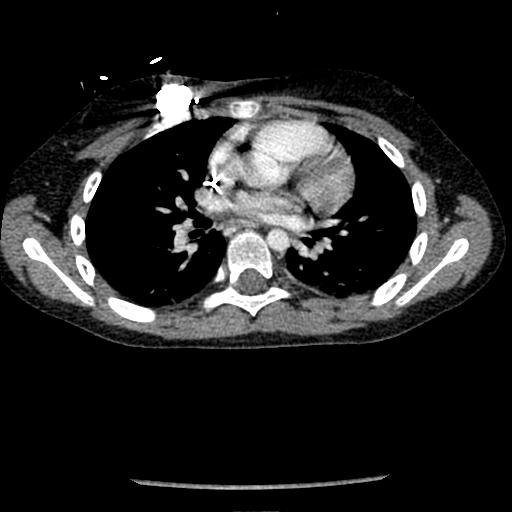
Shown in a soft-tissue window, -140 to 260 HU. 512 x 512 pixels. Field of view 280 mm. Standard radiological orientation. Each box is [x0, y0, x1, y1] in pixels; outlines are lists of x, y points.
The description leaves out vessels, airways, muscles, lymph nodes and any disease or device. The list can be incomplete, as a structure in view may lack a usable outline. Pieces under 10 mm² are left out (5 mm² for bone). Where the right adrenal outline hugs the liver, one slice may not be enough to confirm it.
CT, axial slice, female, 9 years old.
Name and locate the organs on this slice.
Spinal canal: [237, 270, 262, 293]. The right lung is at outline 209,118 229,118 232,123 220,133 207,154 203,179 193,187 191,201 182,196 181,190 173,197 173,204 182,219 169,228 173,233 171,246 148,247 174,254 180,259 175,269 178,275 192,261 201,240 215,232 223,240 223,254 217,268 196,289 186,286 171,289 176,282 174,278 155,298 155,285 143,295 119,288 96,266 88,250 86,221 102,179 117,159 157,134 185,122 with a hole 177,167 188,171 189,182 174,170 with a hole 154,203 169,207 174,212 165,215 156,212 151,207 with a hole 145,265 155,265 156,269 149,273 138,270. The left lung is at [318, 229, 333, 235]; outline 334,127 344,128 372,142 403,177 411,196 415,232 401,260 383,279 371,274 373,266 370,264 367,265 366,276 360,275 364,269 361,266 355,270 340,269 334,239 349,238 352,228 369,220 370,214 364,212 352,220 340,214 354,197 358,172 352,154 333,131. Heart at outline 274,117 299,118 318,124 336,139 351,163 354,177 349,196 335,212 320,221 300,227 272,225 228,213 208,193 206,169 216,144 246,124. Thymus: [249, 115, 270, 120]. Esophagus at [226, 218, 259, 227]. The skeleton is at outline 27,238 33,238 36,240 53,264 82,291 91,297 91,305 77,297 47,264 42,261 32,259 26,253 23,247 23,242; [70, 215, 84, 245]; [76, 255, 94, 285]; [83, 172, 100, 201]; outline 111,297 146,308 154,314 154,318 148,322 140,322 123,317 114,311 109,305 108,300; outline 229,287 231,287 240,295 246,296 262,295 273,287 285,291 288,295 263,305 253,315 245,308 232,303 223,302 213,307 205,306 206,300 212,295 222,292; [216, 268, 223, 280]; [228, 232, 271, 283]; [229, 101, 258, 117]; outline 399,274 404,274 405,280 403,285 396,294 382,304 373,304 372,302 374,300 376,291 383,284; outline 380,138 387,141 400,153 404,164 402,167 397,165 385,153 379,144; outline 460,238 464,238 468,242 468,247 465,253 458,260 447,263 441,267 408,301 400,305 398,304 396,302 397,300 435,268 445,257 454,242; [410, 233, 427, 264]; [412, 182, 426, 215]. Outer skin contour at outline 330,68 372,74 407,93 472,162 485,181 503,221 506,245 494,274 461,304 403,334 372,343 259,349 154,349 114,343 93,335 34,308 1,283 1,211 17,169 98,94 118,84 163,71 209,80 238,80.